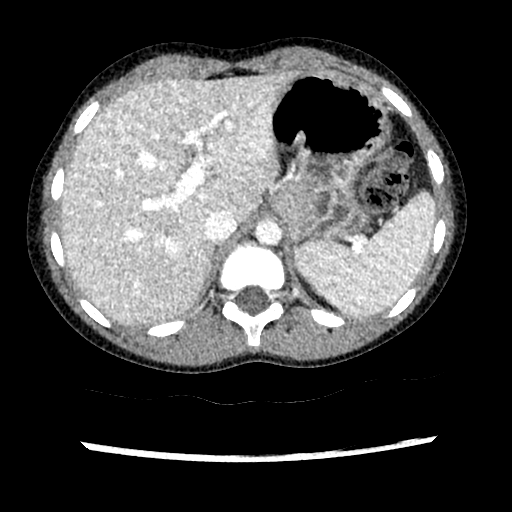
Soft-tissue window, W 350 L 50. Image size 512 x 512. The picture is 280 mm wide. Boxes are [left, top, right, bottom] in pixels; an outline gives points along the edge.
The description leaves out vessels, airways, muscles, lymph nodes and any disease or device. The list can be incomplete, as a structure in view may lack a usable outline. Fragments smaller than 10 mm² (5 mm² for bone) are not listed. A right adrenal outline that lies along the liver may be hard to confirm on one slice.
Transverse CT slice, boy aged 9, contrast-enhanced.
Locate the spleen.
Outline 421,190 428,191 435,202 429,247 411,284 383,313 368,319 346,316 300,275 294,256 299,244 324,238 358,250; about 29.1 cm² on this slice.
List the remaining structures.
Spinal canal: [236, 285, 268, 312]
Liver: outline 294,70 297,72 279,91 267,115 268,130 279,164 277,176 236,229 225,239 212,244 197,297 191,307 178,316 146,325 126,326 109,318 78,287 68,267 62,242 61,208 66,169 72,150 89,123 111,99 147,82 230,78; about 121.0 cm² on this slice
Stomach: outline 310,71 333,74 360,85 381,101 388,118 384,143 358,165 353,175 352,193 362,225 338,237 326,235 314,215 298,171 299,154 282,152 270,128 270,112 280,93 295,76; about 36.5 cm² on this slice
Pancreas: outline 296,176 299,179 309,209 322,234 320,236 308,237 297,242 292,240 284,219 269,204 271,194 281,185; about 5.6 cm² on this slice
Large intestine: outline 393,116 405,124 413,141 415,154 409,167 407,193 395,207 384,213 376,214 366,210 360,203 356,182 362,170 388,142; about 10.3 cm² on this slice
Right adrenal gland: outline 214,244 216,245 214,263 210,276 204,286 204,281 211,260
Skeleton: [50, 233, 64, 265]; [51, 169, 64, 199]; outline 94,102 98,104 96,112 86,126 81,131 76,132 74,130 76,121 83,111; [80, 300, 109, 326]; [148, 321, 183, 336]; [221, 246, 283, 292]; outline 228,301 233,302 240,311 250,316 256,316 265,311 275,302 280,304 283,311 278,318 270,320 264,325 259,336 259,344 255,346 250,345 248,343 248,336 243,327 237,322 228,319 223,314 222,310 226,302; [311, 309, 343, 327]; outline 383,88 388,88 396,93 407,104 410,109 411,115 408,116 403,114 384,95 382,90; [389, 289, 415, 316]; [427, 150, 443, 183]; [433, 220, 445, 252]
Outer skin contour: outline 294,37 331,40 374,57 405,83 443,132 461,173 466,198 466,224 459,255 437,298 416,321 388,341 350,359 318,367 246,363 218,371 179,373 122,359 85,339 60,315 42,288 29,258 26,239 28,200 34,174 74,101 87,84 110,64 151,45 187,42 238,48